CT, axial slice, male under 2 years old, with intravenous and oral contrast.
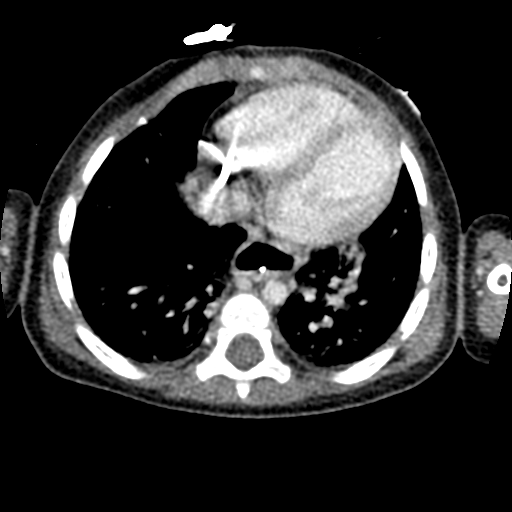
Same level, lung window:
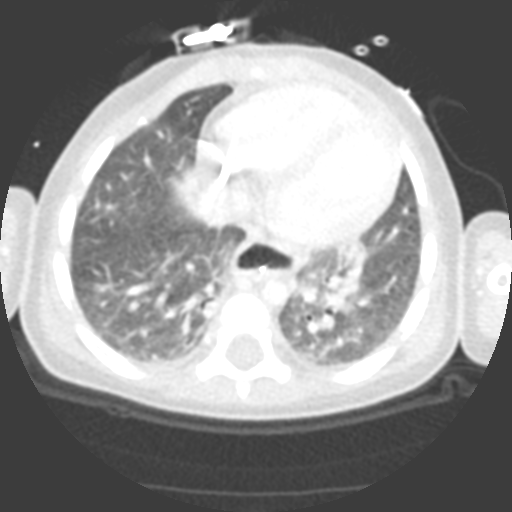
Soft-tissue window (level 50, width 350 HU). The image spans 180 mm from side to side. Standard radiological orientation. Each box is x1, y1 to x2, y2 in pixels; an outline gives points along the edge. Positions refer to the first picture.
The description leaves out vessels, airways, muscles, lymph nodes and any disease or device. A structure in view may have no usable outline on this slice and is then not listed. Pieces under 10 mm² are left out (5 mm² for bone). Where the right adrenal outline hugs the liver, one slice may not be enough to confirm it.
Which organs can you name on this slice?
Right lung, liver, heart, spinal canal, esophagus and left lung.
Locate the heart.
Outline [294, 80, 322, 84, 358, 103, 383, 124, 398, 151, 397, 179, 382, 210, 358, 232, 324, 247, 286, 241, 248, 219, 210, 223, 190, 208, 212, 181, 211, 171, 198, 159, 198, 149, 215, 115, 230, 103, 257, 90].
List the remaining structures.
- Right lung: outline [223, 83, 228, 84, 232, 91, 205, 118, 195, 142, 192, 165, 171, 183, 178, 203, 191, 217, 217, 229, 236, 226, 244, 232, 244, 238, 223, 255, 220, 266, 211, 272, 211, 280, 201, 293, 193, 294, 178, 308, 170, 308, 163, 315, 165, 318, 181, 316, 181, 334, 185, 336, 190, 331, 192, 311, 200, 313, 204, 319, 195, 333, 198, 339, 185, 344, 179, 353, 170, 357, 153, 353, 139, 358, 124, 353, 104, 340, 90, 324, 74, 291, 70, 254, 78, 209, 96, 173, 118, 144, 149, 124, 181, 94] with a hole [143, 283, 150, 286, 144, 292, 135, 296, 125, 294, 129, 287]
- Liver: x1=181 y1=169 x2=210 y2=203
- Spinal canal: x1=225 y1=334 x2=263 y2=371
- Esophagus: x1=232 y1=237 x2=298 y2=279
- Left lung: outline [403, 168, 415, 192, 422, 234, 419, 272, 411, 300, 396, 328, 370, 353, 347, 363, 318, 365, 290, 346, 280, 331, 278, 313, 293, 295, 299, 295, 307, 302, 318, 297, 318, 290, 300, 281, 297, 275, 312, 252, 319, 249, 335, 248, 349, 265, 344, 277, 334, 276, 329, 281, 329, 291, 323, 296, 326, 302, 338, 304, 355, 289, 364, 259, 357, 247, 358, 237, 389, 203]
- Skeleton: x1=53 y1=253 x2=72 y2=306; x1=59 y1=196 x2=75 y2=242; outline [78, 326, 81, 326, 88, 330, 106, 346, 124, 358, 142, 375, 138, 378, 126, 377, 115, 372, 107, 366, 84, 343, 77, 331]; x1=83 y1=138 x2=113 y2=183; outline [240, 294, 252, 295, 267, 311, 268, 321, 265, 328, 271, 334, 269, 340, 275, 358, 289, 369, 287, 380, 280, 382, 268, 375, 238, 380, 223, 373, 214, 374, 204, 380, 198, 377, 197, 366, 210, 356, 218, 342, 218, 331, 224, 326, 221, 316, 225, 305] with a hole [241, 332, 248, 332, 256, 337, 265, 355, 262, 361, 246, 372, 236, 369, 224, 357, 230, 340]; outline [389, 348, 393, 348, 393, 352, 390, 357, 369, 377, 353, 383, 342, 383, 335, 380, 337, 375, 341, 372, 347, 370, 366, 358]; x1=400 y1=142 x2=426 y2=205; x1=401 y1=288 x2=428 y2=339; x1=421 y1=233 x2=436 y2=282; x1=487 y1=263 x2=510 y2=294
- Outer skin contour: outline [258, 43, 301, 45, 333, 52, 358, 62, 392, 83, 412, 101, 431, 135, 460, 203, 461, 225, 465, 229, 482, 215, 510, 219, 511, 288, 507, 303, 510, 311, 486, 363, 469, 355, 458, 339, 446, 362, 429, 377, 385, 399, 306, 416, 229, 418, 158, 407, 76, 383, 56, 374, 38, 356, 25, 333, 21, 309, 17, 306, 11, 312, 1, 304, 1, 204, 21, 192, 28, 193, 37, 204, 46, 179, 84, 123, 102, 102, 131, 80, 168, 59]